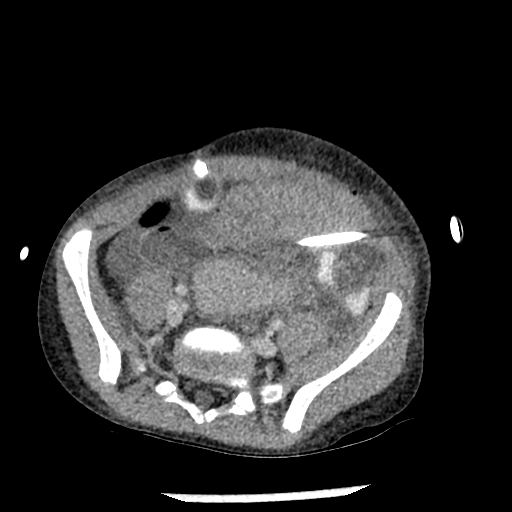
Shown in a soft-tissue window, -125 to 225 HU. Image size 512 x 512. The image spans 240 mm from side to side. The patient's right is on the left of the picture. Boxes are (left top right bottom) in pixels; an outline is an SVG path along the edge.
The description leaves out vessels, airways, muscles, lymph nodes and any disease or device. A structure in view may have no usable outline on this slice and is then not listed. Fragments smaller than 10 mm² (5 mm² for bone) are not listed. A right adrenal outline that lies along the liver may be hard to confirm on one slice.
Pediatric CT, axial slice, 5 y, boy, with intravenous contrast.
Anatomy:
- Small intestine: outline M270 178L300 182L332 198L360 221L380 244L379 264L366 309L348 336L338 338L325 327L318 314L314 288L303 276L243 251L215 249L205 252L181 275L147 267L133 275L117 277L108 269L107 250L122 231L151 228L161 222L176 204L196 213L208 212L239 184Z; 44.1 cm²
- Large intestine: outline M162 198H167L170 201L171 207L166 215L160 221L153 225L144 227H135L132 225L133 219L146 206Z; (182 175 222 211); outline M222 252L248 255L294 274L310 286L313 299L304 305L283 306L247 319L218 318L198 312L192 300L193 271L203 259Z; 17.6 cm²
- Bones: outline M85 229L91 233L87 255V281L91 304L101 325L116 345L120 354V368L114 383L104 381L99 375L100 347L98 340L63 258L66 244L77 232Z; outline M165 381H168L175 386L174 391L181 401L195 406L199 411L197 414L198 415H204L209 410H214L217 412V414L209 421H207L204 417L203 421L201 423H198L189 411L182 405L174 401H167L166 398L170 395L169 394L162 395L156 390L157 386Z; (184 328 241 353); (229 392 254 414); (232 379 245 387); (261 384 281 402); outline M391 292L400 300L401 308L393 327L383 341L361 361L332 380L314 396L303 415L298 430L291 432L285 428L283 426L284 418L298 390L337 368L355 351L375 323L387 294Z
- Skin surface: outline M261 126L290 128L321 137L369 164L391 185L412 213L425 239L431 266L423 330L422 372L409 403L380 425L355 433L322 451L292 457L221 453L159 439L108 421L80 403L60 383L46 359L38 329V294L48 253L64 223L86 198L140 165L159 162L229 132Z